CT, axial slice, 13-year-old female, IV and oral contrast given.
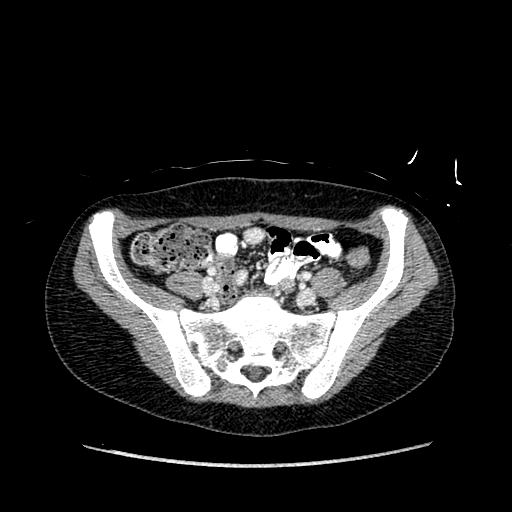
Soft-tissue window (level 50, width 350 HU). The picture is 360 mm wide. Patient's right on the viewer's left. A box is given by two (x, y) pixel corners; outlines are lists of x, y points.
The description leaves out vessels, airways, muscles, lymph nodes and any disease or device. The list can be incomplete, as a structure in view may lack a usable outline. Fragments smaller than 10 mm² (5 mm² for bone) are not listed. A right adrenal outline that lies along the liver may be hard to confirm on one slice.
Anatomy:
[{"structure": "large bowel", "location": ["outline (174, 223) (185, 223) (194, 229) (206, 232) (211, 238) (213, 251) (218, 256) (232, 259) (231, 278) (237, 290) (233, 302) (224, 305) (218, 299) (220, 287) (218, 270) (212, 263) (201, 268) (154, 271) (137, 264) (132, 259) (130, 245) (136, 234) (154, 232)", "(280, 280)-(295, 292)", "(347, 245)-(370, 268)"]},
{"structure": "small bowel", "location": ["outline (268, 225) (286, 228) (295, 236) (321, 231) (331, 232) (341, 244) (343, 253) (336, 260) (322, 253) (319, 260) (312, 260) (301, 265) (293, 278) (285, 279) (277, 285) (269, 285) (263, 280) (268, 260) (269, 241) (267, 238) (255, 245) (238, 247) (230, 255) (223, 255) (216, 249) (215, 239) (222, 233) (233, 234) (240, 241) (245, 228) (249, 226) (262, 228)", "(233, 269)-(248, 284)"]},
{"structure": "bone", "location": ["outline (388, 208) (401, 210) (407, 218) (402, 276) (364, 318) (332, 384) (315, 398) (305, 395) (302, 388) (323, 355) (309, 367) (300, 369) (290, 381) (264, 386) (254, 396) (247, 386) (233, 383) (204, 365) (198, 355) (198, 344) (193, 339) (188, 342) (188, 349) (210, 381) (205, 393) (197, 396) (188, 393) (176, 377) (169, 350) (154, 323) (104, 277) (89, 230) (96, 214) (110, 212) (113, 215) (111, 253) (117, 272) (140, 299) (154, 307) (174, 311) (178, 317) (184, 309) (205, 314) (222, 312) (245, 297) (259, 295) (270, 297) (282, 310) (291, 314) (331, 312) (336, 317) (340, 310) (353, 309) (367, 301) (384, 278) (391, 255) (391, 238) (381, 213) with a hole (238, 339) (244, 348) (244, 356) (235, 361) (226, 346) with a hole (277, 341) (285, 342) (291, 353) (276, 361) (271, 350) with a hole (248, 363) (268, 365) (272, 372) (264, 380) (252, 383) (239, 372) (240, 367)"]},
{"structure": "body surface (skin)", "location": ["outline (223, 177) (322, 180) (384, 192) (417, 208) (434, 227) (443, 244) (455, 286) (453, 334) (435, 370) (414, 390) (365, 417) (336, 427) (308, 429) (275, 437) (243, 437) (160, 419) (109, 398) (77, 379) (52, 345) (44, 308) (50, 267) (73, 223) (88, 207) (108, 196) (150, 192)"]}]